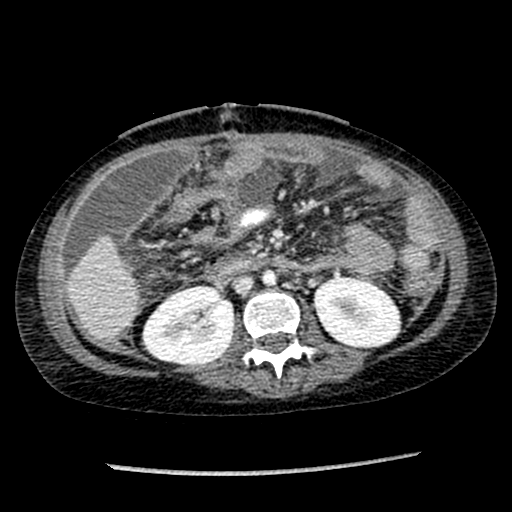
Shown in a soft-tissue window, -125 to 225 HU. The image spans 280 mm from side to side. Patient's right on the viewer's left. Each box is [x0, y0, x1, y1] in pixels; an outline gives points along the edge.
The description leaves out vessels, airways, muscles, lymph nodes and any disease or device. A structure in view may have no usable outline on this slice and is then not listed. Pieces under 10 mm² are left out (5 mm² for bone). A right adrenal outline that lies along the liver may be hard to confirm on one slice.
Axial CT, female aged 8, IV and oral contrast given.
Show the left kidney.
Outline 340,277 363,280 392,300 400,316 400,328 392,340 378,346 354,347 337,340 325,329 314,306 314,295 322,283.
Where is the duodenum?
Outline 232,254 257,258 282,257 298,264 321,260 323,261 323,265 322,268 315,273 279,267 262,267 242,273 220,286 215,286 209,283 203,277 206,269 219,259.
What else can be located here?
- Liver: outline 106,234 111,238 137,286 140,303 127,328 115,339 104,343 93,336 81,321 66,289 66,282 93,244
- Right kidney: outline 197,286 217,290 223,299 232,304 233,333 227,348 219,357 197,364 172,363 155,357 145,348 142,340 145,323 167,298
- Bone: [244, 293, 299, 337]; outline 294,343 297,343 303,348 310,348 312,352 309,354 305,351 302,351 298,358 289,357 283,363 281,375 279,377 271,362 264,360 256,364 254,359 252,357 249,357 246,363 244,359 244,356 248,352 255,349 265,350 273,354 279,354
- Body surface (skin): outline 226,103 281,104 324,112 393,142 438,173 474,215 493,260 497,288 495,313 482,343 450,371 412,391 372,403 282,415 187,417 138,413 76,401 49,385 22,344 14,301 22,250 41,211 74,170 126,130 172,112